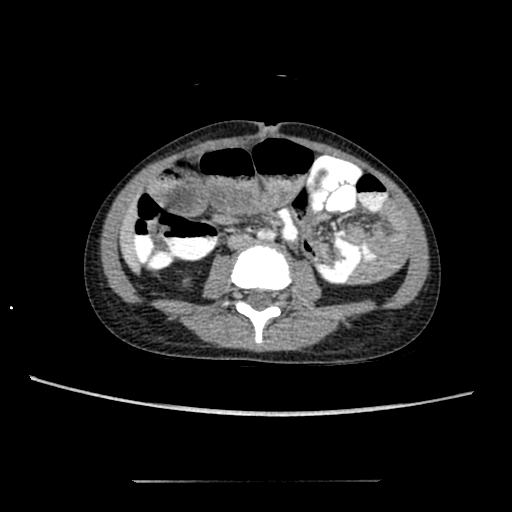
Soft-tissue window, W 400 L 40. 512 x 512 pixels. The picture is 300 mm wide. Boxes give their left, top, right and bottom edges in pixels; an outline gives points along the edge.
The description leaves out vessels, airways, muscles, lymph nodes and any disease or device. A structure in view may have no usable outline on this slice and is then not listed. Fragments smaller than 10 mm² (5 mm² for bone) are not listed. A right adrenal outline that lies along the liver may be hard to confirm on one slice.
Transverse CT slice, boy aged 7, contrast-enhanced.
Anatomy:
The liver is at outline (132, 205) (132, 243) (135, 258) (138, 264) (138, 270) (136, 272) (126, 261) (122, 253) (119, 239) (120, 229) (124, 216). The small intestine is at left=209, top=214, right=245, bottom=224; outline (321, 155) (341, 158) (374, 175) (396, 204) (407, 228) (410, 252) (406, 263) (391, 276) (371, 285) (358, 286) (331, 283) (316, 271) (314, 264) (323, 256) (320, 242) (344, 223) (369, 227) (377, 219) (376, 214) (369, 210) (353, 209) (336, 213) (317, 226) (310, 223) (307, 181). The large intestine is at outline (266, 136) (288, 137) (317, 153) (305, 181) (308, 197) (305, 220) (318, 246) (319, 258) (314, 261) (304, 258) (300, 229) (287, 204) (247, 216) (231, 215) (207, 205) (193, 217) (212, 222) (220, 228) (221, 240) (214, 251) (200, 259) (177, 258) (170, 266) (160, 269) (145, 267) (135, 249) (134, 209) (152, 177) (179, 160); left=245, top=224, right=260, bottom=232. Right kidney at left=181, top=277, right=192, bottom=286. Bones at left=231, top=246, right=290, bottom=289; outline (238, 302) (245, 303) (256, 311) (262, 311) (272, 306) (276, 306) (279, 308) (280, 313) (277, 316) (270, 317) (264, 324) (262, 328) (260, 342) (257, 342) (255, 340) (255, 328) (252, 321) (246, 315) (237, 310) (236, 304). The skin surface is at outline (229, 120) (264, 124) (296, 122) (324, 128) (365, 149) (410, 189) (433, 229) (439, 253) (440, 283) (429, 321) (409, 344) (372, 361) (340, 365) (168, 358) (125, 344) (103, 324) (90, 303) (84, 279) (86, 241) (100, 206) (119, 181) (154, 151) (193, 130).